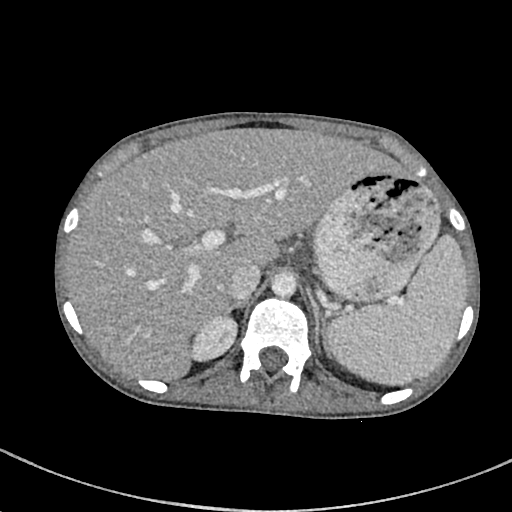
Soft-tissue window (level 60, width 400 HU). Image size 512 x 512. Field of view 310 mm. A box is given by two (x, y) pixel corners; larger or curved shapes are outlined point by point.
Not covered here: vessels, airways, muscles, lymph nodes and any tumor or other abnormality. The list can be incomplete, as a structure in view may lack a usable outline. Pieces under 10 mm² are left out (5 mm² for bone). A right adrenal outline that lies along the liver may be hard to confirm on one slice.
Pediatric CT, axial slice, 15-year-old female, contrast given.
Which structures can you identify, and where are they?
- Spinal canal: (263, 354)-(279, 371)
- Liver: outline (244, 129) (297, 129) (348, 138) (386, 155) (406, 168) (409, 174) (367, 172) (357, 175) (326, 202) (306, 228) (285, 238) (265, 265) (250, 264) (233, 269) (229, 277) (230, 303) (220, 314) (213, 315) (193, 331) (187, 345) (189, 364) (179, 379) (135, 378) (114, 370) (91, 347) (66, 286) (64, 251) (69, 237) (80, 223) (83, 201) (113, 171) (156, 146) (195, 134)
- Spleen: outline (444, 234) (450, 234) (457, 242) (466, 274) (465, 307) (446, 356) (423, 377) (402, 385) (376, 383) (349, 371) (330, 350) (326, 336) (328, 324) (370, 305) (404, 306) (412, 277)
- Stomach: outline (372, 173) (419, 180) (439, 202) (441, 224) (435, 241) (402, 288) (376, 301) (351, 302) (331, 291) (323, 282) (311, 254) (310, 237) (314, 224) (329, 201) (354, 179)
- Pancreas: (311, 266)-(319, 275); (333, 295)-(343, 301)
- Right adrenal gland: (226, 301)-(248, 313)
- Left adrenal gland: outline (306, 287) (311, 293) (317, 309) (325, 319) (325, 341) (331, 356) (329, 358) (326, 355) (322, 341) (321, 316) (318, 317) (318, 342) (320, 346) (320, 352) (318, 352) (316, 348) (315, 316) (305, 289)
- Right kidney: (190, 316)-(237, 361)
- Bones: (64, 209)-(78, 232); outline (66, 302) (69, 302) (74, 309) (78, 323) (81, 328) (80, 333) (71, 325) (66, 317) (64, 312) (64, 304); (139, 380)-(166, 392); outline (268, 299) (283, 300) (293, 304) (302, 312) (306, 321) (310, 354) (303, 363) (299, 384) (294, 392) (290, 389) (293, 376) (283, 370) (288, 362) (288, 355) (277, 345) (263, 347) (258, 352) (260, 366) (257, 369) (251, 369) (246, 380) (240, 379) (244, 364) (244, 350) (241, 342) (245, 337) (255, 307); (382, 389)-(411, 404); (419, 167)-(426, 175); (450, 209)-(464, 229); outline (467, 307) (470, 307) (472, 309) (472, 321) (467, 331) (460, 338) (458, 338) (462, 316)
- Skin surface: outline (222, 112) (312, 114) (386, 128) (415, 148) (453, 194) (469, 222) (475, 243) (479, 268) (479, 311) (473, 336) (462, 359) (427, 398) (398, 413) (350, 419) (168, 407) (122, 393) (101, 378) (80, 356) (60, 318) (54, 287) (56, 235) (70, 198) (92, 165) (123, 138) (167, 122)